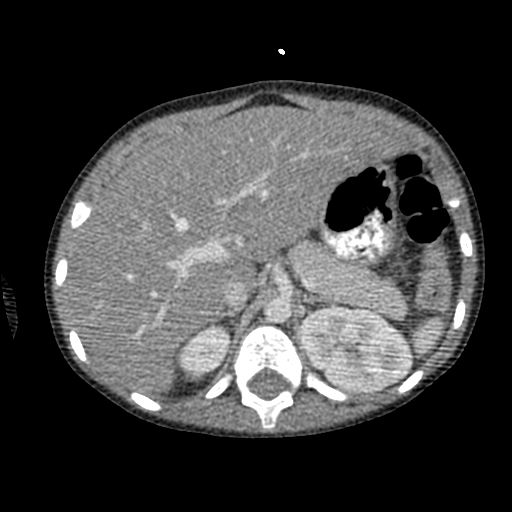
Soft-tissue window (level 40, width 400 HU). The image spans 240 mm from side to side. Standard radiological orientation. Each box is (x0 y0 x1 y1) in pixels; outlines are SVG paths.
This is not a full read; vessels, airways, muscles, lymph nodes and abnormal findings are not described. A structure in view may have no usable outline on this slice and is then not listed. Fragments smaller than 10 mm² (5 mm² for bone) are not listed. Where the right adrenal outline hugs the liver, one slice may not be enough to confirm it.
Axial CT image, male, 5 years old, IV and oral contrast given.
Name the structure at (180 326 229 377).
Right kidney.
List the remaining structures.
Vertebral canal: (250 368 285 399)
Liver: outline M264 106L305 108L359 122L403 140L407 149L382 161L355 167L328 189L312 230L288 247L243 307L198 329L186 339L177 357L175 382L169 389L147 393L126 387L92 359L72 323L66 276L70 253L80 228L109 181L146 150L220 116Z
Spleen: (412 316 443 354)
Stomach: outline M371 164L385 166L393 176L400 238L399 247L373 268L338 256L322 239L319 230L320 214L335 186Z
Pancreas: outline M303 242H311L339 260L397 288L407 299L405 316L402 319H394L378 311L353 307L308 290L298 278L288 257V251Z
Large bowel: outline M409 152L419 155L427 166L445 200L451 223L454 293L451 306L441 314L424 311L414 296L410 252L398 204L394 170V160Z
Left kidney: outline M329 308L370 311L383 318L404 336L411 353L410 370L376 391H348L330 382L308 359L300 334V326L306 317Z
Bone: (55 260 67 285); (70 331 85 360); (71 202 90 227); (132 393 159 410); (206 376 229 398); outline M264 326L275 328L288 338L301 364L299 383L295 386L283 374L267 367L258 370L245 384L251 393L266 401L272 400L285 391L291 395L292 403L279 411L271 427H264L258 412L242 402V392L236 380L238 377L234 367L245 338L253 330Z; (307 375 345 400); (399 371 422 392); (451 201 458 205); (454 301 465 327); (460 233 472 255)
Body surface (skin): outline M281 79L352 86L385 94L415 110L443 137L469 181L481 221L485 273L475 324L462 352L440 377L400 407L363 423L312 435L269 438L208 435L151 423L124 410L90 386L62 354L50 324L44 294V264L52 225L68 190L86 163L117 129L135 116L176 98L250 82Z